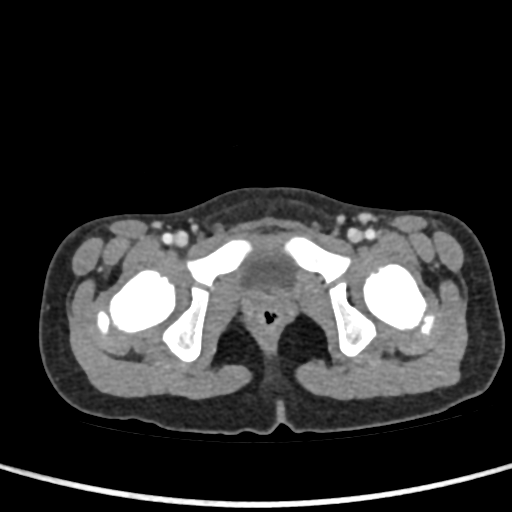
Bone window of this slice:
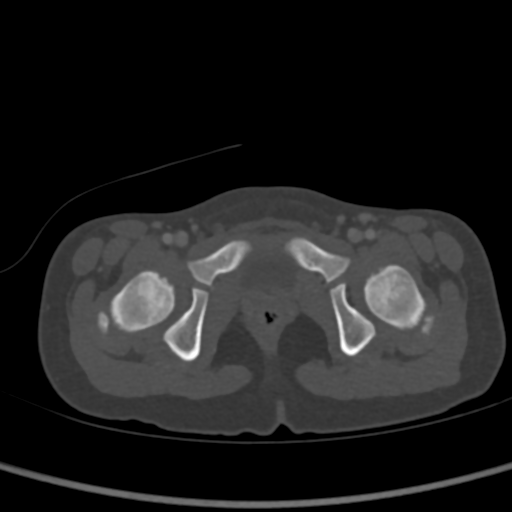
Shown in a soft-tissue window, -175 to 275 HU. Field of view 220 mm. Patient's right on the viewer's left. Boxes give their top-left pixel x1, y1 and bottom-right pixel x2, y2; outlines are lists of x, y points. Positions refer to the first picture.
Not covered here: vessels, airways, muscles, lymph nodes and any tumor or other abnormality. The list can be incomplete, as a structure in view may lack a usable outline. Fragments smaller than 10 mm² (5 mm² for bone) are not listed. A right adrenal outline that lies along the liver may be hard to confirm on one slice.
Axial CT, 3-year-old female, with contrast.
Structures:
[{"structure": "upper right femur", "location": ["x1=97 y1=310 x2=108 y2=334", "outline [143, 270, 159, 272, 171, 282, 175, 291, 174, 307, 161, 322, 138, 331, 125, 332, 113, 322, 109, 304, 113, 296, 131, 278]"]},
{"structure": "bladder", "location": ["outline [257, 248, 280, 249, 292, 255, 301, 273, 297, 299, 264, 290, 236, 290, 240, 267, 246, 256]"]},
{"structure": "rectum", "location": ["x1=252 y1=304 x2=286 y2=343"]},
{"structure": "upper left femur", "location": ["outline [389, 264, 402, 266, 408, 271, 425, 302, 425, 310, 413, 329, 395, 327, 374, 315, 366, 306, 364, 300, 366, 280, 372, 273]", "x1=421 y1=314 x2=435 y2=335"]},
{"structure": "remaining bones", "location": ["outline [234, 240, 246, 242, 249, 249, 234, 269, 218, 275, 205, 286, 207, 304, 199, 353, 190, 361, 183, 360, 167, 345, 164, 334, 190, 306, 192, 292, 199, 285, 190, 271, 189, 265]", "outline [294, 238, 306, 239, 328, 252, 347, 259, 348, 265, 337, 281, 344, 285, 348, 303, 372, 323, 375, 331, 370, 341, 358, 353, 348, 355, 340, 347, 330, 296, 335, 283, 328, 281, 315, 271, 305, 269, 294, 259, 287, 249, 287, 244]"]},
{"structure": "body surface (skin)", "location": ["outline [256, 186, 301, 188, 377, 208, 433, 210, 462, 222, 479, 241, 489, 264, 507, 341, 491, 382, 472, 399, 435, 415, 339, 433, 275, 431, 259, 435, 202, 435, 136, 421, 104, 419, 73, 407, 48, 378, 38, 343, 44, 282, 52, 257, 62, 241, 79, 226, 98, 218, 116, 214, 172, 212, 225, 192]"]}]